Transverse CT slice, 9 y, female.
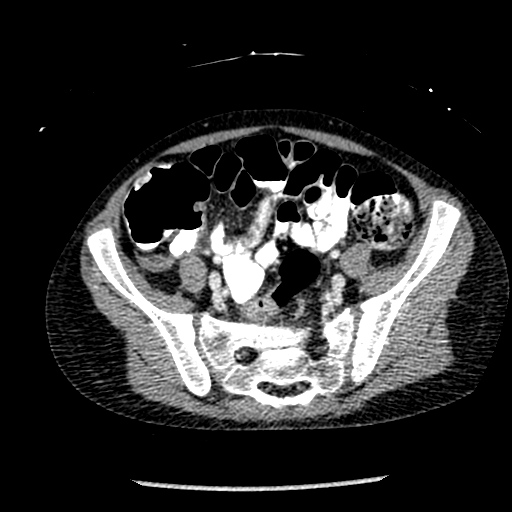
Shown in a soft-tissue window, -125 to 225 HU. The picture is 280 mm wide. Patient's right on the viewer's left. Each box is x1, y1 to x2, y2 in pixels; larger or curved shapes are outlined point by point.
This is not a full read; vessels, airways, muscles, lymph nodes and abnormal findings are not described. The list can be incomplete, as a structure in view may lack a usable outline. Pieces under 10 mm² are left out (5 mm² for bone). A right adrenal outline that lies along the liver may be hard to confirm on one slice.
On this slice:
Large bowel: outline [180, 160, 202, 171, 211, 182, 210, 198, 204, 206, 206, 226, 192, 248, 178, 256, 168, 269, 149, 270, 138, 263, 134, 254, 122, 216, 122, 200, 131, 183, 145, 170, 155, 164]; outline [295, 248, 310, 249, 320, 257, 321, 271, 318, 277, 294, 297, 282, 311, 263, 320, 254, 321, 247, 318, 241, 311, 242, 306, 261, 296, 274, 285, 277, 278, 278, 263, 289, 251]; outline [369, 169, 389, 173, 399, 190, 411, 202, 414, 233, 400, 247, 379, 249, 368, 245, 359, 238, 350, 222, 349, 202, 352, 187, 358, 176]. The small bowel is at outline [255, 133, 268, 133, 277, 139, 304, 139, 318, 147, 333, 149, 357, 170, 357, 175, 348, 195, 345, 236, 329, 250, 320, 252, 296, 243, 285, 233, 279, 234, 275, 241, 279, 254, 265, 270, 259, 289, 248, 300, 237, 303, 224, 281, 221, 258, 212, 251, 211, 233, 220, 219, 224, 244, 230, 238, 243, 234, 264, 197, 262, 188, 257, 190, 251, 203, 240, 210, 226, 192, 217, 191, 204, 170, 187, 158, 193, 150, 211, 143, 232, 151, 239, 138]. The bone is at outline [108, 228, 122, 267, 135, 288, 158, 309, 192, 316, 193, 344, 208, 371, 210, 380, 206, 393, 199, 395, 189, 389, 165, 340, 157, 327, 152, 325, 152, 319, 118, 290, 99, 268, 90, 251, 88, 239, 96, 232]; outline [347, 308, 353, 317, 353, 329, 343, 359, 342, 381, 330, 396, 318, 392, 306, 404, 275, 407, 250, 395, 225, 389, 221, 380, 230, 368, 218, 369, 212, 364, 200, 333, 201, 319, 205, 314, 237, 324, 283, 328, 293, 333, 303, 331, 308, 334, 304, 349, 312, 360, 317, 361, 331, 348, 324, 333, 326, 323] with a hole [242, 345, 255, 347, 258, 356, 246, 366, 234, 366, 234, 352] with a hole [303, 379, 310, 381, 313, 387, 292, 398, 269, 396, 256, 387, 262, 380, 284, 384]; outline [436, 201, 444, 202, 459, 212, 445, 250, 435, 265, 406, 296, 389, 328, 387, 343, 382, 346, 373, 368, 362, 379, 355, 381, 351, 374, 354, 368, 352, 357, 359, 323, 364, 313, 360, 306, 391, 289, 410, 269, 425, 241]. Body surface (skin): outline [262, 108, 293, 108, 328, 114, 385, 140, 449, 181, 487, 223, 510, 268, 510, 298, 489, 359, 478, 381, 466, 395, 432, 411, 377, 425, 306, 431, 208, 432, 151, 425, 117, 415, 86, 398, 65, 377, 48, 340, 46, 292, 54, 265, 88, 207, 134, 157, 168, 134, 216, 114].